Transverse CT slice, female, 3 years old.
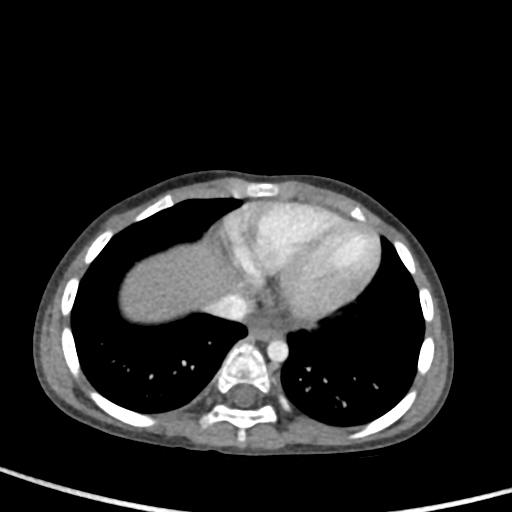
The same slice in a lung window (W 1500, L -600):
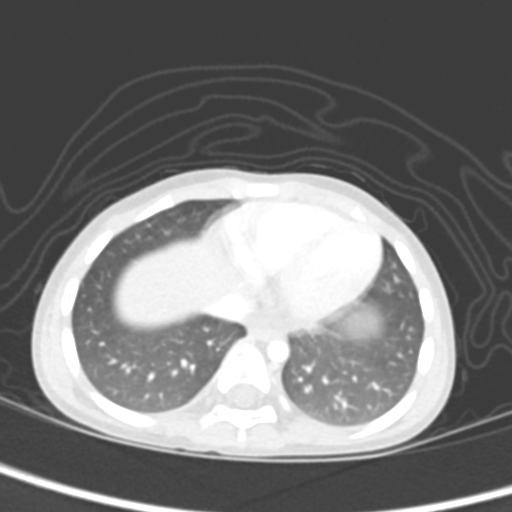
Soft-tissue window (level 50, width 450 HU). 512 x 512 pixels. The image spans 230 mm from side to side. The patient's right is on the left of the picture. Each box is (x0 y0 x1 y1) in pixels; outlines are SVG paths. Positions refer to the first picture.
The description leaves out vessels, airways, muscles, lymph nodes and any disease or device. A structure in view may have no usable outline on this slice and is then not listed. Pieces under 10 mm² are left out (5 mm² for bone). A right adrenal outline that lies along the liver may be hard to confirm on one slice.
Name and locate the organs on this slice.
- Spinal canal: (231 384 257 408)
- Right lung: outline M187 200H229L231 203L215 218H210L196 237L173 241L132 260L115 286V313L121 322L136 330L163 328L205 314L240 324L245 334L229 346L215 372L188 401L162 411H139L109 399L88 378L76 348L72 309L82 279L115 236Z with a hole M183 357L196 365L193 373L179 365Z
- Left lung: outline M383 240L393 247L417 291L423 337L415 372L401 398L380 415L348 425L330 423L304 411L288 396L282 383V369L290 356L288 339L304 334L339 337L332 329L334 325L356 339L366 338L378 330L377 315L361 299L380 269Z with a hole M339 391L349 404L344 410L333 397Z
- Heart: outline M266 199L318 204L374 230L380 241V257L368 284L339 308L308 323L284 324L268 315L239 280L217 239L220 218L244 204Z
- Esophagus: (248 323 281 341)
- Liver: outline M212 233L241 289L161 321L132 320L123 313L120 306L122 286L137 264L173 248L200 242Z
- Skeleton: (62 280 77 312); (62 330 77 372); (86 233 109 261); outline M95 394L101 396L117 406L148 418L151 421V423L148 425H133L114 417L105 411L96 402L93 397Z; (140 197 171 218); outline M218 406H224L233 410L252 411L259 410L267 406L271 408L275 416L271 421H259L247 427L244 431L243 438H240L239 429L227 420L214 421L206 425L203 423L205 417Z; (219 345 268 391); (248 184 275 195); (280 396 289 409); (354 212 361 218); outline M411 393L414 395L411 404L397 419L387 426L372 433L365 435L359 434L375 420L394 408L406 396Z; (396 243 414 271); (418 339 433 372); (420 290 433 319)
- Outer skin contour: outline M210 170L312 175L343 182L381 204L416 239L443 290L453 338V371L449 390L437 413L423 428L397 443L364 451L240 458L207 451L147 447L124 441L72 418L51 400L36 372L33 337L40 301L63 256L81 233L112 206L165 180Z